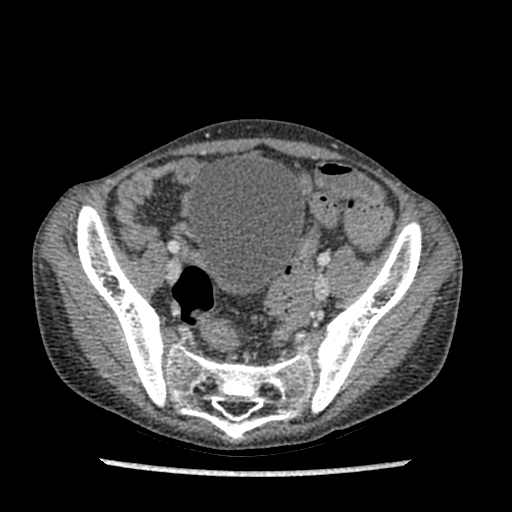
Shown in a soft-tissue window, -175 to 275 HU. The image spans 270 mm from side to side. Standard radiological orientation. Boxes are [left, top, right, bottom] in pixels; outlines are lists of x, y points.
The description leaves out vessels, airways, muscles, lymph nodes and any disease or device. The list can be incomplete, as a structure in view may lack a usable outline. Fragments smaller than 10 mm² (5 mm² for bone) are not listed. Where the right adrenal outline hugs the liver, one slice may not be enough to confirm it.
Axial CT image, 12-year-old boy, with intravenous contrast.
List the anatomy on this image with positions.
The small intestine is at outline 183,157 196,158 204,161 205,164 197,172 190,186 183,184 174,173 166,173 153,182 152,193 139,206 135,218 139,223 156,229 159,234 156,238 150,239 140,252 131,251 120,236 120,226 115,217 120,184 139,169 154,168; outline 184,192 187,192 189,194 187,201 187,222 192,236 190,238 186,235 183,237 187,245 190,248 193,248 197,251 201,259 201,263 194,260 183,260 181,258 182,247 170,232 172,227 180,221 181,205 183,198 182,195; [298, 160, 384, 199]. Large intestine at outline 188,262 201,266 207,271 213,284 213,313 215,316 227,319 232,323 240,342 239,349 227,352 215,349 196,329 180,317 173,302 170,288 180,268; outline 317,190 324,191 339,204 353,196 378,200 393,211 393,223 385,239 371,253 355,247 341,225 332,230 321,230 313,259 315,278 311,307 287,340 276,346 271,336 277,322 266,309 267,295 275,277 309,232 312,223 309,201. Urinary bladder at outline 237,155 259,156 281,164 297,179 303,195 302,224 295,244 267,282 252,293 235,291 214,274 198,249 190,222 190,194 198,175 210,163. Skeleton: outline 84,206 96,211 120,269 158,317 163,346 161,370 165,383 162,405 157,404 147,392 134,365 118,317 89,280 81,264 77,225; outline 178,344 187,352 217,364 264,368 290,360 300,353 305,354 311,368 309,401 293,417 266,421 246,430 241,437 233,438 208,419 180,413 176,409 171,394 167,354 with a hole 210,372 224,380 222,386 213,394 190,394 188,392 with a hole 265,381 280,388 282,401 275,399 265,404 255,395 259,384 with a hole 217,400 228,403 253,400 258,403 246,414 235,417 218,405; outline 411,223 415,223 420,230 419,260 411,283 401,298 374,324 332,399 322,409 313,411 312,399 320,382 321,371 317,361 318,351 327,336 328,325 365,292 389,257 397,237. The outer skin contour is at outline 236,119 271,119 304,125 348,144 379,163 432,202 444,215 459,245 462,275 449,351 436,376 415,395 384,413 308,443 252,451 217,451 164,437 135,425 85,400 60,378 48,358 38,326 32,253 44,218 72,187 109,174 196,129.